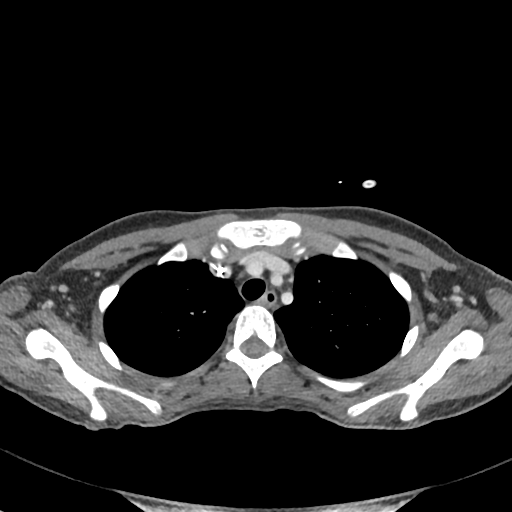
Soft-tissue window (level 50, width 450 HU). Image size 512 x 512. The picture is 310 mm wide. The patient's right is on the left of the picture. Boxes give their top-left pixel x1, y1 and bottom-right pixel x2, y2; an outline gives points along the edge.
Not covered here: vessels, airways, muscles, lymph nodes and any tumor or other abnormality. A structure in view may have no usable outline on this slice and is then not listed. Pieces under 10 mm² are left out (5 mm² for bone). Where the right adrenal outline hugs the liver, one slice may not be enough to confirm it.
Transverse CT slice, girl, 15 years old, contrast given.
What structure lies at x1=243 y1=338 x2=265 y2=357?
Spinal canal.
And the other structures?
- Right lung: outline [189, 260, 205, 264, 214, 278, 228, 280, 243, 306, 225, 326, 219, 346, 196, 367, 178, 375, 155, 375, 129, 365, 116, 354, 106, 338, 104, 317, 108, 307, 120, 289, 141, 270, 167, 262]
- Thymus: x1=246 y1=246 x2=271 y2=254
- Esophagus: x1=260 y1=291 x2=276 y2=306
- Left lung: outline [321, 255, 369, 263, 386, 277, 407, 306, 409, 321, 401, 346, 390, 359, 371, 371, 351, 377, 333, 377, 305, 365, 288, 347, 278, 324, 278, 311, 294, 300, 296, 267]
- Bones: outline [39, 329, 47, 331, 57, 339, 84, 371, 108, 384, 156, 401, 159, 404, 158, 411, 154, 413, 140, 401, 116, 389, 98, 386, 94, 388, 93, 395, 106, 415, 101, 420, 93, 418, 90, 415, 92, 410, 91, 402, 66, 379, 61, 366, 53, 358, 37, 359, 28, 351, 26, 338, 30, 332]; outline [115, 285, 118, 286, 117, 293, 106, 307, 102, 311, 100, 310, 100, 295, 106, 288]; outline [100, 342, 108, 346, 114, 353, 121, 368, 120, 369, 111, 365, 103, 356, 99, 347]; outline [179, 244, 183, 244, 185, 247, 186, 257, 183, 260, 168, 259, 160, 263, 158, 262, 163, 256]; x1=211 y1=246 x2=222 y2=258; x1=218 y1=220 x2=300 y2=248; x1=221 y1=244 x2=227 y2=252; outline [249, 306, 261, 306, 271, 315, 275, 331, 275, 341, 273, 346, 270, 347, 258, 337, 254, 331, 239, 345, 240, 351, 253, 359, 261, 357, 270, 351, 274, 351, 282, 357, 281, 361, 274, 363, 260, 375, 255, 387, 252, 385, 252, 381, 246, 372, 235, 362, 226, 357, 226, 354, 234, 347, 233, 340, 238, 316]; x1=293 y1=242 x2=299 y2=248; x1=296 y1=248 x2=304 y2=253; outline [318, 378, 324, 378, 337, 382, 360, 382, 362, 384, 357, 388, 349, 391, 340, 391, 327, 385]; x1=333 y1=243 x2=355 y2=258; outline [465, 330, 471, 330, 482, 338, 483, 346, 481, 351, 474, 358, 459, 358, 454, 361, 443, 375, 427, 388, 417, 400, 415, 404, 417, 414, 414, 417, 408, 420, 403, 420, 400, 417, 409, 397, 403, 392, 394, 393, 357, 415, 352, 415, 348, 412, 348, 409, 353, 405, 381, 394, 399, 390, 413, 383, 432, 366, 442, 350]; outline [391, 273, 399, 276, 407, 283, 411, 293, 411, 297, 409, 300, 405, 298, 394, 286, 390, 279]; outline [415, 326, 417, 326, 418, 328, 416, 340, 409, 351, 402, 355, 402, 346, 406, 335]
- Skin surface: outline [335, 205, 366, 206, 400, 216, 435, 234, 472, 260, 510, 278, 510, 389, 469, 411, 410, 429, 349, 428, 302, 411, 213, 409, 158, 426, 92, 430, 64, 421, 1, 388, 1, 280, 33, 270, 79, 238, 138, 212]